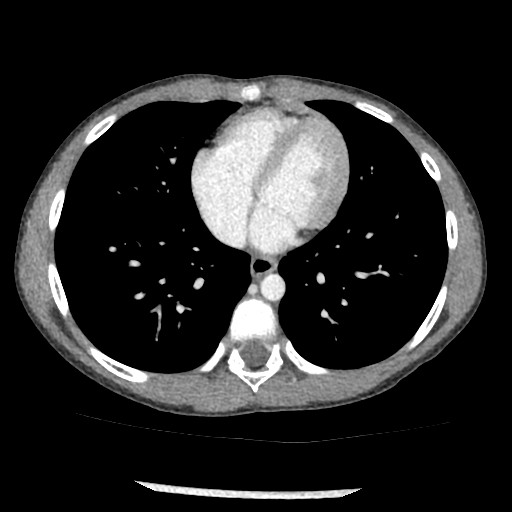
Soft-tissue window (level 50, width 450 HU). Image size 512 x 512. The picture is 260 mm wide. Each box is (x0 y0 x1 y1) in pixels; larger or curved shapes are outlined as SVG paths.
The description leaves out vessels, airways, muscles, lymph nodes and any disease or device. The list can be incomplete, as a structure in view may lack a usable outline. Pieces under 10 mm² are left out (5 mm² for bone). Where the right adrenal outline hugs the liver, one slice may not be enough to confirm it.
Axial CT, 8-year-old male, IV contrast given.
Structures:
Right lung at outline M216 101L235 102L238 107L226 115L196 149L189 170V188L199 218L208 232L224 246L240 250L249 257V283L233 306L227 328L217 346L202 363L184 371H151L133 367L97 347L80 328L70 310L54 249L68 185L86 149L127 114L155 102L205 104Z with a hole M129 259H138L142 264L138 268H128Z with a hole M198 275L206 281L199 290H195L191 285Z with a hole M140 290L145 291L146 296L135 300L132 296Z with a hole M177 299L192 311L178 314L175 311Z with a hole M159 301L162 303V328L155 342L157 314L148 312Z. Heart at outline M260 107L322 116L339 132L347 153V181L335 213L303 243L273 254L243 250L216 237L200 213L191 179L196 156L220 126L237 114Z. The spinal canal is at outline M250 339H258L267 346V358L260 364L250 365L245 362L241 356V348L243 344Z. The esophagus is at outline M254 256H265L271 259L274 263L273 269L263 275H253L251 272V260Z. The left lung is at outline M315 100L344 102L394 128L413 149L435 183L443 205L447 260L441 284L427 314L413 334L390 355L360 367H325L309 361L296 350L280 322V303L286 293V281L278 270L280 261L312 241L331 224L350 183L348 144L340 128L325 113L309 105Z with a hole M379 263L389 271V278L379 274L361 280L353 274L355 269L373 271Z with a hole M317 271L326 276L322 286L315 280Z with a hole M323 307L340 323L338 326L319 316Z. Thymus at (278 100 308 109). Skeleton at outline M51 265L55 268L57 272L65 295L67 302V310L65 313H63L58 308L52 295L48 279V268Z; (49 191 63 227); (86 116 113 142); outline M93 349L121 364L142 372L146 376V378L143 381H130L116 375L105 368L93 356L91 352Z; (204 345 223 370); outline M275 345L279 347L281 364L279 368L272 375L263 381L255 390L233 372L229 366L228 361L230 355L235 350L243 361V367L245 370L249 372H262L267 367L266 365L271 355L272 348Z; outline M251 299L259 300L271 309L273 315V331L263 336L235 339L231 334V325L235 311L241 303Z; (242 86 258 98); outline M287 344H290L293 349L304 360L321 368L323 372L309 373L301 369L288 356L286 352Z; (358 103 391 121); outline M443 289L445 290V300L436 320L425 336L418 343L412 345V342L417 331L430 312L441 290Z; (422 154 439 179); (446 212 457 247). The outer skin contour is at outline M184 74L231 78L291 75L323 80L378 96L418 124L442 148L460 173L473 198L483 229L485 286L477 308L460 332L435 356L390 388L371 397L321 409L222 417L181 415L148 407L104 387L60 355L31 320L16 286V245L28 198L55 151L89 115L140 86Z.